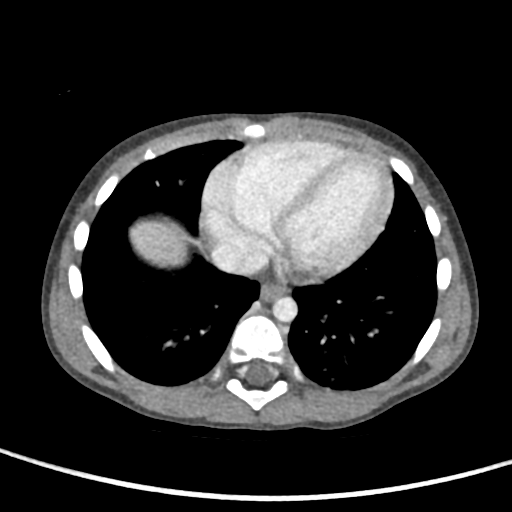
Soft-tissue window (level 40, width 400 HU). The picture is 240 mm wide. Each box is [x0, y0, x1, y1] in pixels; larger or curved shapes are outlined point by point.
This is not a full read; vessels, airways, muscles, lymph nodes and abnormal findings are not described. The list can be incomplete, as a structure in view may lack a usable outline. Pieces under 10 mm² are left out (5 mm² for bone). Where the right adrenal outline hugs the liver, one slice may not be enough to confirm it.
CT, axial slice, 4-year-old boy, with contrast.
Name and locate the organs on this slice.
The vertebral canal is at [246, 363, 269, 386]. Right lung: outline 215,140 234,140 239,145 209,170 195,218 189,218 177,209 154,208 137,215 126,227 125,240 140,277 134,282 139,286 159,285 181,276 200,259 220,272 256,282 259,293 235,323 225,348 211,368 183,383 152,383 120,365 92,327 84,304 82,258 92,224 102,205 134,169 174,150 with a hole 170,337 180,340 174,348 164,350 162,344. Left lung at outline 396,176 411,191 433,242 433,314 412,353 386,378 354,389 348,384 333,387 331,385 336,379 332,376 323,385 302,370 288,343 290,329 300,310 294,291 326,285 351,268 374,245 386,229 394,207 with a hole 371,325 381,330 373,340 365,335 with a hole 324,331 328,335 335,333 337,337 328,340 325,345 328,352 322,355 318,342. The heart is at outline 286,139 320,140 358,150 384,164 392,181 389,212 374,240 349,265 314,281 269,280 233,267 210,244 202,220 204,187 219,163 254,144. The esophagus is at [261, 284, 284, 301]. Liver: outline 156,218 166,219 175,223 186,234 186,256 182,264 173,266 156,264 141,255 132,243 130,238 131,227 140,220. Bone at [68, 266, 82, 297]; [74, 222, 88, 249]; outline 83,326 86,326 94,333 108,353 113,367 112,370 106,368 97,359 89,348 83,335; [95, 176, 117, 205]; [145, 149, 154, 158]; outline 232,379 237,380 241,386 247,391 257,390 267,392 279,381 283,381 286,383 286,390 273,399 267,401 259,409 254,409 245,400 228,389 227,384; outline 252,316 262,316 276,327 282,341 282,346 277,351 270,351 268,355 280,357 280,362 269,361 262,357 252,357 244,361 233,361 231,359 230,354 232,351 238,355 244,356 246,354 246,352 239,347 233,348 232,341 238,326 244,320; [244, 125, 264, 136]; [390, 158, 413, 183]; outline 436,319 440,321 440,326 437,335 429,349 419,360 415,362 414,359 416,356 416,350 418,345 433,321; [425, 206, 440, 235]; [437, 258, 451, 289]. Body surface (skin): outline 290,111 343,114 383,126 409,143 441,183 463,231 477,285 477,328 471,347 458,367 434,386 359,424 336,430 277,432 209,429 153,419 73,378 54,357 44,334 42,284 60,219 88,171 118,143 158,124 203,114.